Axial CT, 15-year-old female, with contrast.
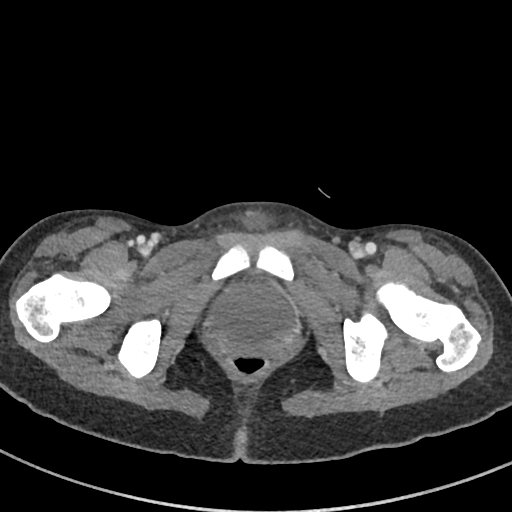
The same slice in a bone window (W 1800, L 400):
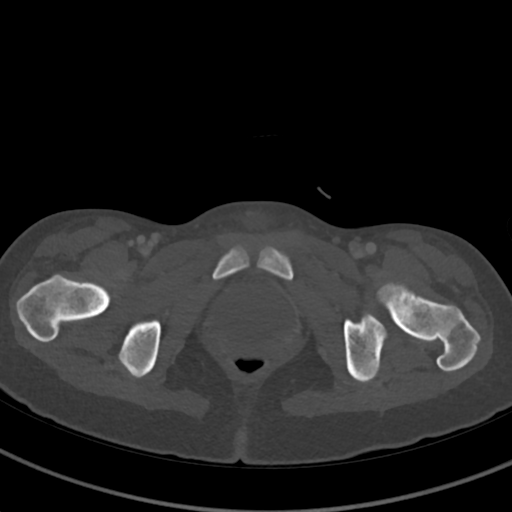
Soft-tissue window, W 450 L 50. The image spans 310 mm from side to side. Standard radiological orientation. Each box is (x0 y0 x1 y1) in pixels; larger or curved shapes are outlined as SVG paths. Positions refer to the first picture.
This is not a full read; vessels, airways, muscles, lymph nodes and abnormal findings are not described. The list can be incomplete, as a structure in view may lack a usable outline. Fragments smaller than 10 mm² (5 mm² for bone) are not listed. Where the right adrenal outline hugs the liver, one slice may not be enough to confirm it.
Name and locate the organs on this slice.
| Structure | Location |
|---|---|
| Urinary bladder | outline M248 279L268 282L284 296L295 315L291 326L281 337L256 348L240 347L224 340L208 323L210 310L220 294L233 284Z; 16.4 cm² |
| Rectum | (228 354 269 379); 3.0 cm² |
| Right proximal femur | outline M56 274L73 282L90 283L102 287L108 292L110 303L104 311L92 317L59 321L56 337L51 341L43 342L35 339L27 331L26 325L19 320L16 302L33 286Z; 14.4 cm² |
| Left proximal femur | outline M389 282H401L423 298L443 305L456 306L481 338L476 344L472 358L454 370L446 371L440 368L437 358L445 351L443 342L438 337L426 341L405 332L393 321L387 307L376 298L377 289Z; 16.3 cm² |
| Other bones | (118 319 161 377); outline M236 246L241 247L247 254L249 263L248 266L215 280L212 277V274L219 260Z; (257 246 293 280); (343 313 387 382) |
| Skin surface | outline M237 202L289 204L344 228L384 224L426 226L470 244L510 288V407L479 423L402 447L315 463L256 465L189 459L120 445L62 425L1 391L0 257L26 230L53 214L88 209L114 210L174 225Z |